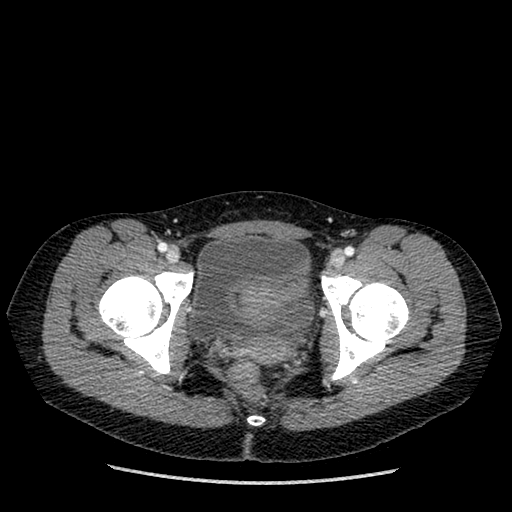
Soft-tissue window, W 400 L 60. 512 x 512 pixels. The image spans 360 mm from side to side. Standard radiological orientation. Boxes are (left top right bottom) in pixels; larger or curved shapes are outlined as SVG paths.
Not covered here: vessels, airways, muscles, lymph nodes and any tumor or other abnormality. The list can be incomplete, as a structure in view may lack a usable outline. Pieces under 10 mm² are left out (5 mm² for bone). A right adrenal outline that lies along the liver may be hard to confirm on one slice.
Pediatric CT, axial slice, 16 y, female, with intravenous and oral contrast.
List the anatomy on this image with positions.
- Large intestine: (287 276 309 297)
- Urinary bladder: outline M241 237L296 241L308 250L310 262L305 272L286 280L257 277L242 283L233 293L236 310L248 320L262 321L292 305L306 304L310 322L305 329L294 334L255 331L234 338L195 340L189 320L198 279V256L211 242Z
- Rectum: (226 360 264 403)
- Uterus and cervix: (232 333 295 364); (239 281 283 317)
- Right femoral head: outline M128 277H138L149 282L157 291L161 302L159 317L154 327L148 332L134 337L123 336L114 331L102 319L99 312L100 301L108 288Z
- Left femoral head: outline M375 283L383 284L395 290L402 297L407 308V318L403 327L395 335L382 341L366 339L358 334L352 325V312L350 309V303L355 294L362 288Z
- Other bones: outline M190 271L193 273L191 288L180 304L169 339L170 369L167 373H158L147 361L126 345L124 339L126 337L142 336L155 327L158 328L168 318L170 304L162 299V293L156 289L154 277L162 272L177 274Z; (247 416 264 425); outline M323 275L327 277L349 275L361 282V288L352 294L348 301L341 306L342 321L350 333H356L366 340L384 341L386 343L382 351L361 362L347 375L337 380L332 379V376L339 361V336L334 316L322 289L321 278Z
- Skin surface: outline M244 190L284 192L360 216L408 220L433 228L454 240L480 270L499 313L495 344L467 398L429 423L366 451L321 461L281 464L171 457L119 441L53 407L32 379L8 317L14 291L42 244L62 227L82 218L116 212H152L208 196Z